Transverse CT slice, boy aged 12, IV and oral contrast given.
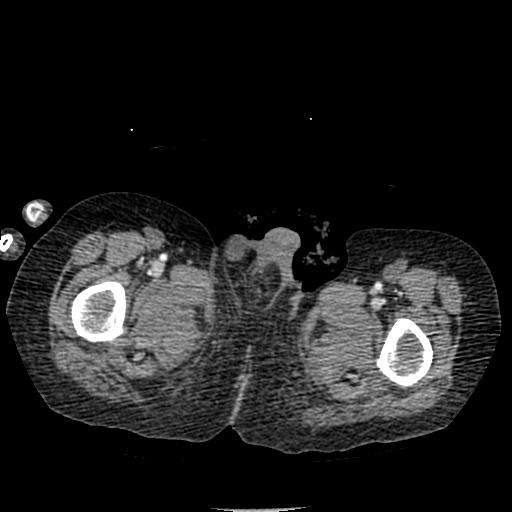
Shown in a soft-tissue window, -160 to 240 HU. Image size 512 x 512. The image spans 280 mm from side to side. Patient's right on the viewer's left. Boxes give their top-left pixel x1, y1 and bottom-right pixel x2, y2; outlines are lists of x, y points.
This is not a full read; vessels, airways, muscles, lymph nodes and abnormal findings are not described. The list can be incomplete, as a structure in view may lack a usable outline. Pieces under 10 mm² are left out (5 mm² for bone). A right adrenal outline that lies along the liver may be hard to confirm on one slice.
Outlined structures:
- Right proximal femur: outline [111, 281, 121, 284, 125, 291, 124, 316, 121, 330, 116, 336, 109, 339, 88, 339, 81, 335, 74, 326, 72, 318, 73, 302, 84, 289]; 7.9 cm²
- Gonad (testis): outline [236, 234, 243, 235, 246, 238, 247, 249, 239, 259, 233, 261, 226, 256, 225, 246, 227, 241]; 1.5 cm²
- Left proximal femur: outline [400, 318, 407, 318, 412, 321, 426, 336, 432, 349, 432, 360, 429, 367, 419, 379, 406, 386, 392, 379, 378, 365, 384, 343, 392, 327]; 7.8 cm²
- Skin surface: outline [108, 192, 133, 192, 168, 202, 189, 213, 218, 237, 287, 228, 299, 240, 297, 271, 308, 284, 327, 279, 339, 266, 349, 239, 362, 230, 421, 229, 455, 236, 482, 257, 497, 291, 499, 330, 485, 368, 463, 405, 440, 429, 405, 441, 340, 452, 286, 454, 254, 445, 230, 432, 203, 441, 152, 438, 66, 417, 47, 403, 26, 368, 10, 325, 8, 297, 21, 249, 34, 240, 50, 221, 76, 203]